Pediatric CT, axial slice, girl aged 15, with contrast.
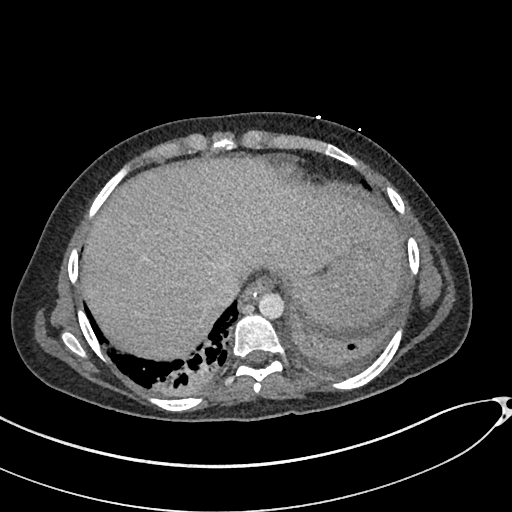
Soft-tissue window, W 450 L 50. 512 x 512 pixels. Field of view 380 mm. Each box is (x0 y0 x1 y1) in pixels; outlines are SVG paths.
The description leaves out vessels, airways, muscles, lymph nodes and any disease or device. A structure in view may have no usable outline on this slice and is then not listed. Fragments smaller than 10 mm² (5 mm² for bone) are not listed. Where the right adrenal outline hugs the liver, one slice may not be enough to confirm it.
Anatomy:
Spinal canal: (247 350 266 364)
Right lung: (94 326 104 340); outline M113 352L121 355H131L143 360H152L154 362L171 363L174 361H179L180 364L177 368L172 369L162 379L157 377L147 387L136 382L126 373L122 372L119 369L111 356Z; outline M232 305L235 307L237 312L235 319L226 328V333L220 334L221 338L218 341L211 339L210 333L216 321Z
Heart: (268 153 326 185)
Esophagus: outline M263 274H267L273 278L276 284L262 295L256 303L249 304L244 302L241 298V294L244 287L250 281Z
Liver: outline M213 156L257 158L291 184L346 186L367 196L389 213L399 229L403 256L401 270L398 272L390 258L376 246L367 241H354L323 267L301 278H289L267 267L253 271L237 296L215 319L207 335L187 355L155 360L116 348L92 315L80 285L82 249L92 220L106 199L134 176L157 166Z
Spleen: outline M355 243L367 244L389 260L397 275L398 290L385 315L373 325L354 333L331 331L315 324L302 313L288 282L302 280L321 271Z
Bones: outline M67 332L77 340L84 352V355L82 356L73 351L65 343L63 335Z; (68 250 78 282); outline M80 311L84 314L89 323L97 340L99 350L103 359L93 350L83 334L78 319V313Z; outline M122 170H124L125 172L120 180L95 213L91 216L90 208L98 194L105 185Z; (151 398 201 411); (214 139 232 148); (234 315 283 356); outline M275 361L281 364V370L269 373L259 381L258 383L260 385V388L256 392L253 386L257 382V380L254 377L247 374H236L240 366H246L253 369H264Z; outline M328 145L340 150L349 156L356 163L354 165L326 153Z; outline M398 331L401 334L398 346L391 359L378 374L369 381L357 387L338 388L334 386V384L356 376L367 369L383 353L392 338Z; outline M388 188L392 189L401 198L404 205L403 212L399 211L392 203L387 192Z; (408 238 419 273)
Skin surface: outline M249 112L314 116L351 128L384 149L412 176L452 229L467 263L471 318L459 348L431 369L372 397L326 411L259 421L181 423L145 419L93 405L43 382L18 352L12 333V306L46 223L64 193L97 158L140 132L178 120Z